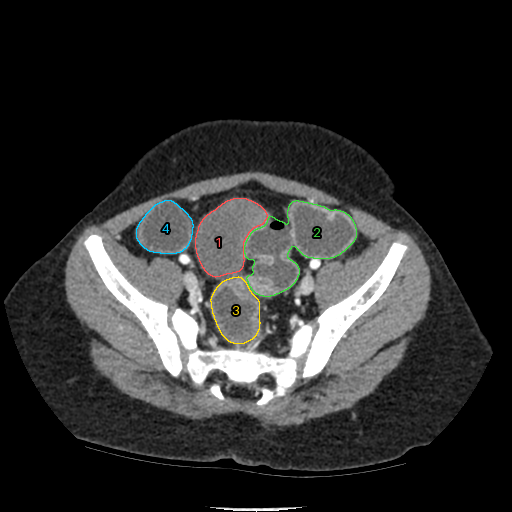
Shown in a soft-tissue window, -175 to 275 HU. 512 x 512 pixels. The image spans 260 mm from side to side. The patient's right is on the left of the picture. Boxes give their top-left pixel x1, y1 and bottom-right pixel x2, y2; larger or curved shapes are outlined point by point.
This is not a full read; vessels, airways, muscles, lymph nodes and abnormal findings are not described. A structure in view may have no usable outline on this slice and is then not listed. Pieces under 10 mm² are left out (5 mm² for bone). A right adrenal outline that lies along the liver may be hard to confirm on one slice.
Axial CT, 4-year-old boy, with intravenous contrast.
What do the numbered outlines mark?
1: bladder
2: large bowel
3: rectum
4: small bowel
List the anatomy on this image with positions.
Small bowel: outline [164, 200, 171, 200, 176, 203, 192, 220, 191, 239, 186, 248, 180, 252, 160, 253, 149, 251, 136, 238, 136, 228, 139, 222, 155, 204]; area 6.1 cm²
Bladder: outline [233, 198, 246, 198, 257, 203, 265, 210, 267, 217, 262, 224, 248, 233, 243, 242, 242, 268, 239, 271, 215, 277, 208, 274, 202, 267, 196, 253, 195, 237, 202, 219, 222, 203]; area 9.6 cm²
Rectum: outline [238, 276, 246, 282, 259, 301, 259, 329, 252, 339, 244, 343, 230, 342, 221, 334, 212, 313, 210, 301, 214, 290, 222, 281]; area 6.6 cm²
Large bowel: outline [295, 200, 345, 212, 355, 224, 356, 237, 344, 251, 330, 258, 307, 257, 292, 246, 287, 256, 299, 268, 295, 282, 274, 295, 259, 295, 251, 289, 246, 279, 253, 272, 254, 261, 245, 256, 245, 242, 253, 230, 266, 223, 269, 216, 286, 224, 288, 206]; area 16.2 cm²
Bone: outline [91, 235, 101, 238, 103, 247, 112, 263, 132, 286, 145, 297, 167, 306, 167, 324, 175, 334, 182, 364, 177, 375, 173, 375, 165, 367, 154, 341, 138, 317, 106, 287, 84, 243]; outline [177, 309, 186, 313, 197, 324, 198, 330, 195, 337, 196, 346, 194, 349, 187, 349, 182, 344, 180, 337, 173, 328, 171, 318]; outline [395, 242, 406, 246, 406, 249, 390, 282, 378, 299, 344, 332, 317, 373, 302, 375, 310, 342, 306, 350, 293, 359, 296, 376, 282, 395, 277, 395, 277, 379, 271, 371, 262, 372, 254, 380, 246, 382, 231, 379, 223, 370, 212, 368, 200, 383, 194, 381, 187, 364, 189, 355, 197, 350, 205, 353, 238, 350, 274, 359, 288, 358, 292, 339, 301, 327, 299, 322, 312, 328, 311, 342, 323, 312, 363, 285]; x1=211 y1=385 x2=223 y2=399; x1=257 y1=389 x2=273 y2=405
Body surface (skin): outline [219, 119, 301, 121, 346, 137, 380, 165, 400, 201, 437, 247, 487, 340, 489, 352, 485, 366, 465, 401, 429, 441, 384, 463, 335, 471, 285, 471, 229, 461, 162, 459, 104, 447, 80, 438, 64, 424, 42, 395, 22, 358, 8, 318, 6, 300, 11, 288, 150, 150, 180, 130]